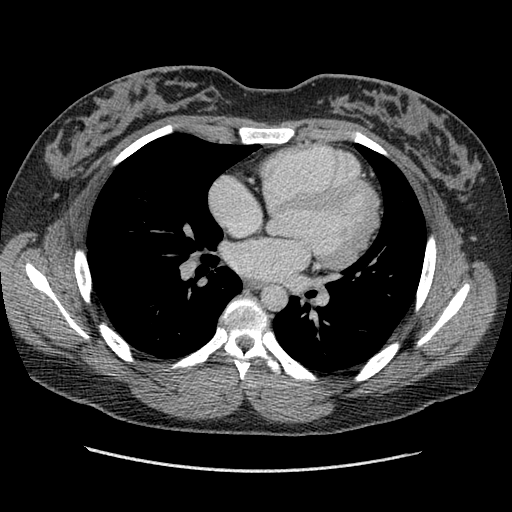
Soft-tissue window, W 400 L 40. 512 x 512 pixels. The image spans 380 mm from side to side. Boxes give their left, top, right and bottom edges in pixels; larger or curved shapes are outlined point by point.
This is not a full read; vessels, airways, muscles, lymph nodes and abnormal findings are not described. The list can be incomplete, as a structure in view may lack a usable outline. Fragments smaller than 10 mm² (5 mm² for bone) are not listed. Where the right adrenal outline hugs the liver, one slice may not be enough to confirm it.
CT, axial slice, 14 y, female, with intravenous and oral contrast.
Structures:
Vertebral canal: left=236, top=336, right=253, bottom=348. The right lung is at outline (171, 134) (188, 134) (213, 144) (253, 146) (254, 150) (224, 169) (207, 190) (207, 209) (221, 229) (221, 238) (213, 249) (204, 245) (187, 253) (177, 267) (183, 282) (193, 280) (196, 269) (203, 263) (202, 256) (210, 254) (218, 261) (214, 266) (207, 266) (208, 272) (215, 274) (217, 268) (227, 267) (241, 281) (241, 290) (225, 304) (217, 317) (213, 334) (200, 347) (177, 357) (160, 357) (128, 342) (111, 321) (92, 280) (86, 242) (94, 205) (116, 168) (143, 146) with a hole (185, 221) (196, 234) (193, 240) (181, 231) with a hole (164, 228) (174, 234) (152, 234) (148, 231) with a hole (162, 253) (181, 253) (182, 255) (167, 258) (162, 256) with a hole (206, 274) (208, 282) (197, 288) (194, 283) with a hole (189, 285) (192, 286) (192, 295) (188, 301) (185, 296); area 131.2 cm². Left lung at outline (359, 145) (394, 164) (415, 195) (425, 222) (421, 272) (409, 306) (374, 353) (348, 367) (321, 371) (295, 359) (280, 344) (274, 331) (274, 319) (295, 296) (303, 311) (299, 317) (306, 317) (313, 323) (314, 337) (319, 341) (321, 323) (331, 325) (320, 319) (318, 314) (318, 308) (330, 301) (327, 284) (342, 278) (343, 272) (366, 253) (380, 232) (384, 217) (382, 184) (374, 167) (357, 149) with a hole (385, 245) (387, 247) (377, 262) (366, 268) with a hole (360, 270) (361, 275) (352, 281) (353, 275); area 76.4 cm². Heart at outline (312, 141) (349, 147) (361, 154) (372, 167) (383, 200) (381, 221) (373, 241) (336, 275) (305, 285) (276, 283) (240, 273) (228, 264) (218, 248) (223, 232) (207, 204) (207, 193) (213, 180) (246, 156) (267, 146); area 110.1 cm². Esophagus at left=242, top=277, right=265, bottom=287. Right breast at outline (169, 67) (206, 68) (228, 77) (239, 90) (235, 105) (228, 111) (176, 113) (140, 123) (121, 134) (60, 195) (52, 196) (38, 185) (33, 173) (36, 149) (59, 117) (86, 97) (116, 82); area 61.6 cm². Left breast at outline (328, 75) (358, 77) (395, 86) (431, 100) (446, 110) (477, 139) (493, 164) (501, 189) (501, 210) (491, 216) (468, 214) (444, 198) (421, 166) (383, 136) (351, 121) (302, 111) (297, 104) (299, 91) (310, 81); area 66.7 cm². Bone at outline (27, 264) (30, 264) (45, 277) (56, 299) (74, 323) (88, 336) (86, 338) (79, 334) (68, 323) (68, 321) (60, 311) (57, 304) (45, 292) (38, 289) (32, 283) (26, 272); left=74, top=252, right=90, bottom=301; outline (102, 325) (106, 326) (125, 342) (128, 347) (129, 355) (131, 358) (130, 361) (127, 361) (120, 357) (106, 342) (100, 330) (100, 326); outline (165, 126) (171, 126) (171, 130) (148, 141) (123, 159) (117, 162) (115, 161) (118, 155) (136, 140); outline (218, 328) (223, 329) (228, 337) (231, 335) (232, 331) (236, 329) (241, 331) (257, 328) (262, 336) (266, 332) (270, 332) (283, 351) (309, 372) (313, 378) (296, 378) (288, 373) (281, 362) (263, 342) (262, 346) (265, 350) (264, 356) (254, 355) (247, 358) (238, 357) (235, 354) (227, 352) (225, 349) (226, 343) (223, 342) (203, 361) (184, 366) (177, 365) (183, 359) (206, 345) (214, 337) with a hole (245, 332) (255, 341) (253, 347) (244, 355) (235, 344) (234, 339) (236, 336); left=226, top=301, right=252, bottom=312; left=235, top=360, right=249, bottom=378; left=240, top=127, right=293, bottom=143; left=253, top=306, right=258, bottom=309; left=269, top=361, right=277, bottom=370; outline (357, 132) (375, 142) (385, 151) (385, 153) (372, 149) (356, 141) (355, 137); outline (393, 344) (397, 345) (397, 349) (393, 356) (384, 366) (365, 379) (357, 379) (357, 377) (367, 363) (373, 357); outline (430, 240) (433, 240) (435, 244) (434, 271) (427, 295) (422, 304) (417, 308) (417, 291) (420, 283) (420, 278) (422, 275) (426, 247); outline (465, 284) (467, 284) (469, 288) (458, 310) (427, 341) (419, 344) (418, 342) (437, 323) (451, 300). Body surface (skin): outline (180, 65) (216, 68) (252, 88) (289, 88) (321, 74) (376, 78) (428, 97) (474, 132) (493, 162) (509, 214) (511, 271) (510, 293) (495, 344) (481, 375) (468, 392) (397, 421) (344, 433) (280, 437) (191, 433) (136, 425) (70, 401) (32, 377) (18, 349) (1, 294) (1, 218) (12, 182) (40, 134) (75, 101) (122, 76) (149, 68).